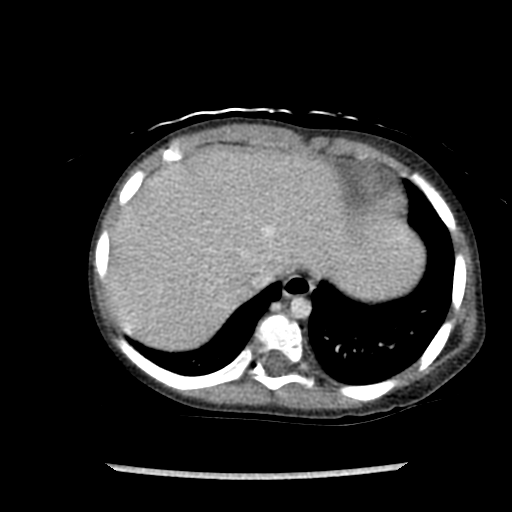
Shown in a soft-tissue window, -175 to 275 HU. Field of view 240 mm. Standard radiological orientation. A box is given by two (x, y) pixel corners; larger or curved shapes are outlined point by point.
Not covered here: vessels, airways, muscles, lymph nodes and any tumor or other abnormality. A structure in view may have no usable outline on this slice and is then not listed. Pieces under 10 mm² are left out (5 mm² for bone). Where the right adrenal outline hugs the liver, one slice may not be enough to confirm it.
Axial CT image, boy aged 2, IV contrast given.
On this slice:
[{"structure": "vertebral canal", "location": ["(263, 351)-(288, 374)"]},
{"structure": "right lung", "location": ["outline (277, 282) (281, 286) (278, 298) (267, 305) (243, 347) (228, 363) (213, 371) (191, 375) (179, 373) (159, 365) (138, 348) (138, 345) (141, 345) (169, 354) (198, 350) (221, 330) (242, 305)"], "area": "area 7.9 cm²"},
{"structure": "left lung", "location": ["outline (407, 182) (423, 195) (449, 234) (453, 251) (451, 300) (440, 325) (414, 361) (378, 381) (342, 381) (330, 374) (310, 341) (312, 293) (324, 282) (344, 298) (374, 307) (406, 298) (416, 290) (428, 268) (428, 247) (408, 221) (410, 198) with a hole (384, 340) (389, 343) (395, 341) (396, 346) (392, 350) (380, 348) (377, 343)"], "area": "area 26.6 cm²"},
{"structure": "heart", "location": ["outline (359, 166) (383, 168) (393, 174) (403, 188) (406, 199) (404, 213) (396, 223) (382, 231) (364, 232) (354, 216) (349, 193) (349, 178) (352, 171)"], "area": "area 6.8 cm²"},
{"structure": "esophagus", "location": ["(281, 275)-(312, 297)"], "area": "area 1.3 cm²"},
{"structure": "liver", "location": ["outline (220, 148) (289, 154) (327, 165) (337, 181) (347, 225) (356, 237) (371, 238) (402, 224) (414, 231) (425, 254) (420, 277) (408, 288) (407, 263) (402, 257) (394, 256) (361, 273) (347, 294) (313, 270) (298, 266) (239, 304) (210, 337) (196, 347) (159, 349) (133, 338) (115, 318) (107, 293) (108, 259) (118, 221) (137, 192) (155, 173) (195, 154)"], "area": "area 82.8 cm²"},
{"structure": "spleen", "location": ["(357, 259)-(405, 297)"], "area": "area 2.9 cm²"},
{"structure": "bone", "location": ["(96, 232)-(109, 276)", "(120, 172)-(143, 203)", "outline (122, 341) (156, 366) (174, 374) (187, 377) (205, 376) (216, 372) (230, 364) (245, 350) (250, 351) (251, 357) (241, 374) (235, 379) (209, 387) (179, 389) (160, 381) (137, 365) (122, 349) (120, 345)", "(163, 147)-(181, 160)", "outline (259, 363) (264, 374) (268, 377) (275, 378) (287, 375) (297, 375) (307, 380) (312, 380) (313, 383) (309, 387) (304, 383) (292, 381) (280, 386) (277, 389) (271, 389) (256, 379) (255, 376) (257, 375) (255, 373) (252, 373) (252, 371)", "(257, 315)-(301, 361)", "outline (388, 381) (392, 382) (393, 385) (387, 391) (372, 399) (359, 400) (349, 397) (343, 393) (343, 391) (349, 387) (366, 386)", "outline (415, 174) (432, 188) (443, 200) (453, 217) (453, 228) (445, 223) (424, 190) (412, 177)", "outline (445, 324) (449, 324) (451, 327) (449, 329) (447, 338) (442, 348) (432, 361) (424, 369) (421, 369) (420, 368) (423, 360) (422, 358) (425, 351) (439, 330)", "(452, 256)-(466, 308)"]},
{"structure": "body surface (skin)", "location": ["outline (223, 116) (268, 117) (305, 126) (347, 128) (380, 135) (410, 148) (439, 173) (468, 219) (481, 275) (484, 336) (475, 355) (459, 372) (432, 394) (409, 407) (357, 417) (305, 419) (193, 408) (159, 393) (123, 366) (99, 330) (89, 296) (89, 250) (100, 213) (120, 176) (152, 143) (187, 124)"]}]